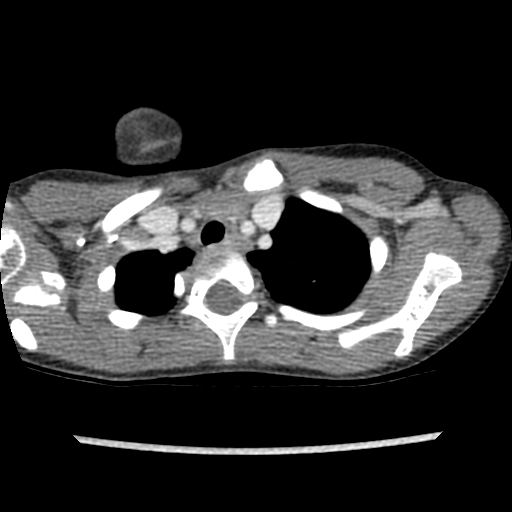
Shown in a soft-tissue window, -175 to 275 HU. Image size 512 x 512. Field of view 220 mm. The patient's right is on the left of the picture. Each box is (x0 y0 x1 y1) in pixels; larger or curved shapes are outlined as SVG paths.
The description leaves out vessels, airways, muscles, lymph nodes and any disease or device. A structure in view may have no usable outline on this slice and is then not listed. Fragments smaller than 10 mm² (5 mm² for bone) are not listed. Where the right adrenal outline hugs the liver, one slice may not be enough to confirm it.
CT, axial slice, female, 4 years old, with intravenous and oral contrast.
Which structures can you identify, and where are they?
[{"structure": "spinal canal", "location": ["(205 280 241 314)"]},
{"structure": "right lung", "location": ["outline M183 250L189 253L190 258L189 262L173 275L170 306L158 312L146 313L126 309L119 304L116 277L118 265L124 258L143 251H156L162 255H168Z"]},
{"structure": "left lung", "location": ["outline M291 199L339 216L356 228L365 240L369 262L367 276L352 299L337 309L315 311L278 300L266 286L262 271L250 261V254L272 246V233Z"]},
{"structure": "esophagus", "location": ["(227 232 251 251)"]},
{"structure": "skeleton", "location": ["(0 228 22 285)", "(11 318 36 349)", "(14 284 59 306)", "(41 271 64 290)", "(97 266 114 291)", "outline M155 189H158L160 192L153 201L149 204L143 205L133 213H131L123 220L121 224L109 232L104 231L101 222L112 208L121 205L127 198L136 193H141Z", "(109 310 141 329)", "(175 274 184 295)", "outline M232 254H237L246 265L253 280V288L245 294L227 279L220 278L207 289L202 302L211 312L224 316L232 314L248 302H255L257 306L235 336L233 357L225 359L224 347L219 336L199 318L183 313L182 310L188 305V298L196 279H210L212 277L210 273L224 266L225 261Z", "(244 159 282 191)", "outline M282 306H288L301 312L316 316H339L359 311H362L363 313L357 319L348 324L334 329L321 330L304 325L299 321L286 319L280 311V308Z", "(300 190 341 211)", "outline M431 252L447 256L456 262L461 271V279L445 288L437 297L432 310L415 331L409 352L400 356L395 354L404 337L400 327L374 333L350 347H343L339 342L340 334L380 322L402 308L423 268L426 255Z", "(370 237 387 271)"]},
{"structure": "outer skin contour", "location": ["outline M144 108L164 114L175 124L179 133V157L184 163L195 166L213 164L265 148L369 143L400 150L443 176L481 188L510 216V277L484 312L444 348L412 367L373 378L322 380L225 373L110 381L40 367L21 353L1 306L0 229L4 211L1 205L11 189L32 174L53 169L101 170L112 167L117 161L116 131L120 121L129 112Z"]}]